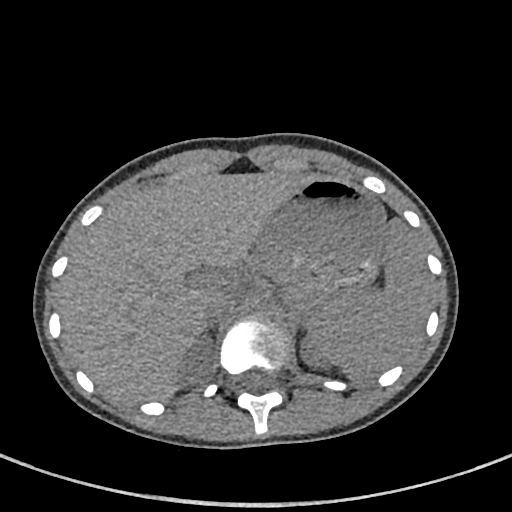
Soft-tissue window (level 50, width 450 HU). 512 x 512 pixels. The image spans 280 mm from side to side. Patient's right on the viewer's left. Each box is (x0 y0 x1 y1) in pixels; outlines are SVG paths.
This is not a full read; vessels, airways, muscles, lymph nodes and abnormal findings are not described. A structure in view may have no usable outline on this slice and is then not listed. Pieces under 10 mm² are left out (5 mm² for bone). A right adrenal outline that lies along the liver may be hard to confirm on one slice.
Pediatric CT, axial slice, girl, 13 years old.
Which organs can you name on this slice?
Spinal canal, liver, spleen, stomach, pancreas, right kidney and left kidney.
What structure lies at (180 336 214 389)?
Right kidney.
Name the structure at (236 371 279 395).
Spinal canal.
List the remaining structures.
- Liver: outline M292 170H309L311 173L290 189L259 222L240 257L200 263L185 274L184 281L189 286L218 294L222 300L179 361L178 390L175 393L154 401H123L84 373L66 340L58 300L74 257L112 204L136 190L174 178Z
- Spleen: outline M394 217L410 225L423 248L434 284L433 303L425 334L417 348L373 379L358 383L320 351L308 334L359 312L379 298L385 285V239Z
- Stomach: outline M319 173L340 176L360 184L383 207L386 219L380 270L369 287L327 289L256 267L248 261L247 250L256 229L286 196Z
- Pancreas: outline M280 278L292 280L318 290L346 293L361 290H378L379 293L370 303L363 307L313 326H307L298 323L294 318L286 293L279 280Z
- Left kidney: outline M303 338H305L312 347L327 361L331 367L329 370L314 369L308 366L303 361L300 355V345Z
- Bones: (49 314 60 337); (52 257 67 276); (76 372 93 391); (82 206 101 225); (142 402 163 414); (204 385 216 396); (221 322 272 373); outline M271 392H277L281 396V401L280 403L272 406L269 409L266 419V431L262 433H257L255 430L254 419L250 411L238 404V398L244 393L253 396H262Z; (325 381 345 389); (364 177 384 192); (379 367 401 385); (404 212 419 226); (426 313 437 335); (428 256 441 273)
- Skin surface: outline M282 132L324 137L371 156L396 174L433 215L449 245L458 288L455 327L436 369L407 400L377 421L345 435L303 443L239 449L184 447L130 433L81 408L64 392L52 374L38 340L33 314L34 285L40 262L68 214L113 171L162 146L195 138H233Z